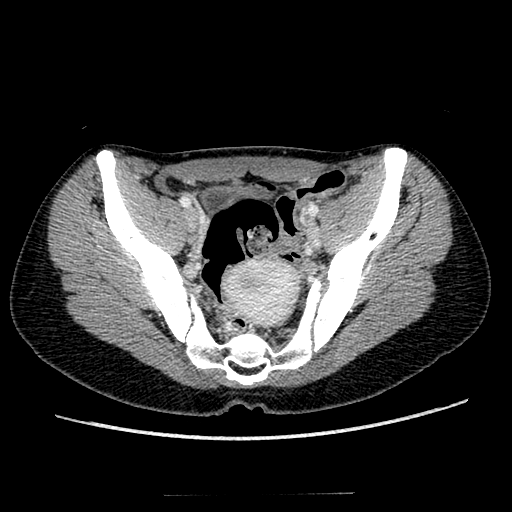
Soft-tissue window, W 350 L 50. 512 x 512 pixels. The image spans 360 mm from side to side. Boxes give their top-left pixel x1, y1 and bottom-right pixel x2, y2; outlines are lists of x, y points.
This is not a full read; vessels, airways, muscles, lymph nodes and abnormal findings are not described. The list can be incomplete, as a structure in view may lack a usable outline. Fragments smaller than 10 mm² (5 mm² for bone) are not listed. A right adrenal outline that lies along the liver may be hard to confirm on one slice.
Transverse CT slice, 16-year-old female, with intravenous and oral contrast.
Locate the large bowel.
Outline [333, 167, 346, 172, 346, 187, 326, 199, 307, 200, 297, 215, 304, 229, 303, 264, 262, 256, 231, 267, 225, 273, 225, 301, 247, 321, 249, 327, 244, 333, 231, 332, 199, 273, 201, 239, 210, 216, 243, 197, 273, 202, 278, 195, 310, 184, 321, 172].
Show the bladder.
Outline [208, 187, 226, 189, 237, 194, 238, 197, 215, 209, 208, 211, 202, 204, 199, 196, 201, 191].
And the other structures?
- Uterus with cervix: outline [256, 259, 276, 259, 287, 262, 295, 268, 298, 275, 299, 287, 295, 304, 283, 320, 271, 326, 256, 323, 236, 310, 229, 302, 225, 291, 229, 271]
- Small bowel: outline [257, 180, 262, 180, 274, 184, 277, 188, 274, 194, 271, 197, 262, 197, 251, 194, 248, 190, 248, 186, 251, 182]
- Bone: outline [389, 148, 399, 148, 406, 154, 397, 213, 385, 237, 365, 259, 361, 283, 351, 307, 329, 339, 313, 350, 307, 361, 293, 369, 272, 369, 264, 379, 248, 385, 229, 379, 221, 368, 195, 365, 187, 353, 187, 344, 174, 335, 146, 284, 139, 263, 128, 255, 108, 225, 96, 160, 103, 150, 113, 155, 119, 192, 134, 225, 148, 241, 171, 257, 181, 276, 187, 303, 195, 302, 213, 340, 221, 345, 243, 334, 252, 334, 276, 354, 298, 330, 312, 285, 320, 284, 321, 295, 327, 291, 328, 274, 336, 253, 356, 240, 373, 217, 386, 175, 384, 153] with a hole [230, 360, 248, 367, 264, 363, 265, 367, 257, 374, 243, 376, 230, 368, 227, 363]
- Body surface (skin): outline [386, 143, 403, 144, 418, 151, 449, 182, 477, 232, 491, 280, 489, 304, 473, 334, 455, 350, 393, 389, 344, 407, 298, 415, 276, 415, 247, 407, 234, 407, 215, 417, 170, 415, 114, 401, 70, 380, 46, 364, 14, 325, 9, 304, 10, 287, 34, 216, 68, 167, 95, 146, 121, 144, 153, 152, 198, 151, 226, 146, 291, 146, 333, 152]